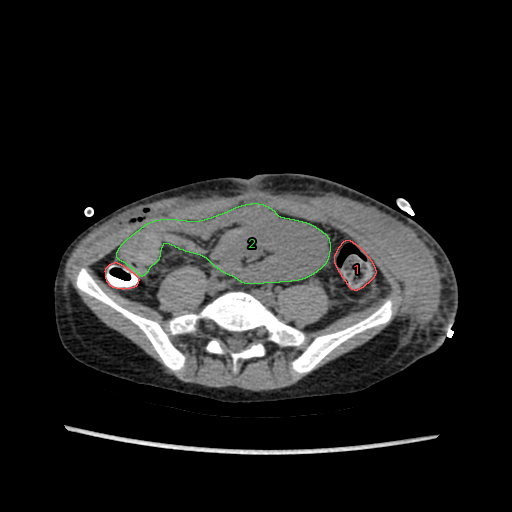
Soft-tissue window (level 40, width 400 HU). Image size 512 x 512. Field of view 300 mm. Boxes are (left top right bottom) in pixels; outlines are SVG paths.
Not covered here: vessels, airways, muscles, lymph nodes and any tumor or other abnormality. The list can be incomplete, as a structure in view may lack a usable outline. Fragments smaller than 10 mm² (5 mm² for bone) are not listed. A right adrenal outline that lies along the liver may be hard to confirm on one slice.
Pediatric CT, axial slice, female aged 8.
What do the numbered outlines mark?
1: large intestine
2: small intestine
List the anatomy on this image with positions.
| Label | Position |
|---|---|
| Large intestine | (104 262 139 289); (334 240 376 290) |
| Small intestine | outline M251 203L268 206L281 217L309 223L325 233L330 242L326 263L313 274L298 280L244 283L221 271L205 257L168 243L163 244L159 259L142 276L116 257L120 245L149 222L160 219L198 221Z |
| Skeleton | outline M83 269L95 284L114 303L132 314L157 323L167 336L172 346L183 356V364L178 369H173L168 366L155 349L146 333L136 323L109 304L79 288L77 285V278Z; (170 314 197 333); outline M236 292L248 294L258 301L279 322L302 334L303 340L296 345H282L271 338L272 333L263 324L248 329H230L224 327L214 319L201 314L207 306L220 297Z; (207 341 221 352); (232 344 263 361); outline M387 302L390 303L391 310V314L387 321L367 327L354 333L328 352L307 371L299 372L293 367V362L298 359L317 338L340 332L362 322L378 311Z |
| Outer skin contour | outline M263 174H307L331 180L406 216L427 232L445 253L457 285V312L447 338L428 355L360 391L258 403H226L127 381L81 363L67 350L56 324L54 284L64 253L84 231L119 208L171 188L215 178L250 179Z |